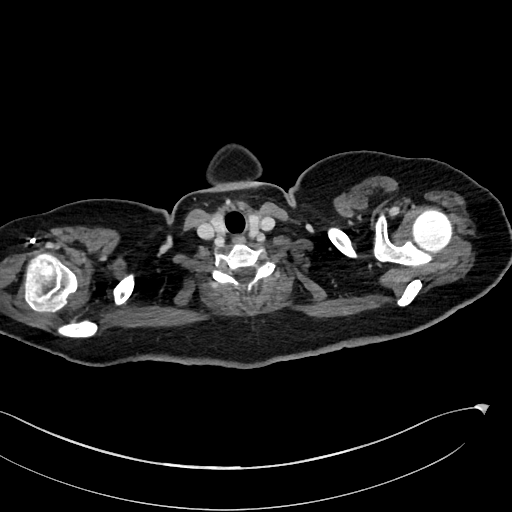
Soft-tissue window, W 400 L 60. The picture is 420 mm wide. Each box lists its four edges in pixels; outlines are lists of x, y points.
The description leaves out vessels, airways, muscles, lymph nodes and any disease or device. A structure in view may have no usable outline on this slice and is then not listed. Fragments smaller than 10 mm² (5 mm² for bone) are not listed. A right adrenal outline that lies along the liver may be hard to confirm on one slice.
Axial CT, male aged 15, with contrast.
On this slice:
- Spinal canal: left=233, top=267, right=255, bottom=282
- Esophagus: left=231, top=235, right=247, bottom=243
- Skeleton: left=26, top=254, right=77, bottom=310; left=59, top=321, right=96, bottom=336; left=113, top=275, right=133, bottom=304; outline (215, 270) (227, 274) (232, 277) (237, 283) (234, 284) (231, 282) (219, 282) (213, 277) (213, 273); outline (237, 244) (247, 246) (254, 251) (261, 250) (255, 262) (252, 265) (240, 265) (235, 268) (231, 268) (224, 259) (220, 258) (216, 265) (216, 255) (221, 254) (227, 256) (234, 246); outline (268, 262) (274, 265) (271, 273) (269, 275) (259, 278) (248, 288) (249, 284) (254, 280) (258, 269); outline (332, 228) (340, 230) (348, 237) (351, 247) (355, 253) (354, 257) (346, 255) (334, 245) (328, 236) (328, 232); outline (382, 216) (385, 219) (386, 223) (387, 238) (393, 245) (401, 247) (408, 241) (418, 250) (427, 254) (430, 259) (422, 264) (406, 265) (395, 261) (383, 261) (377, 258) (374, 252) (376, 244) (376, 224); outline (414, 280) (419, 280) (421, 283) (421, 287) (409, 303) (405, 305) (400, 305) (398, 303) (398, 300) (403, 295) (407, 286); left=413, top=211, right=451, bottom=251
- Outer skin contour: outline (228, 145) (238, 145) (250, 152) (258, 162) (262, 176) (282, 188) (290, 186) (316, 162) (354, 150) (406, 158) (430, 158) (448, 164) (487, 189) (510, 219) (510, 269) (484, 295) (414, 333) (247, 369) (168, 361) (91, 366) (0, 334) (2, 224) (72, 202) (96, 198) (130, 200) (157, 208) (170, 208) (204, 184) (211, 160)